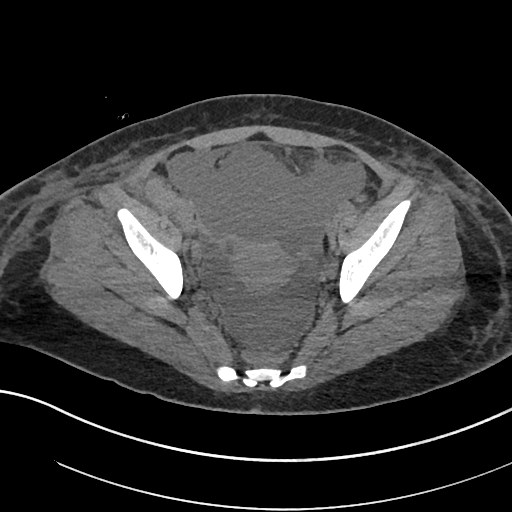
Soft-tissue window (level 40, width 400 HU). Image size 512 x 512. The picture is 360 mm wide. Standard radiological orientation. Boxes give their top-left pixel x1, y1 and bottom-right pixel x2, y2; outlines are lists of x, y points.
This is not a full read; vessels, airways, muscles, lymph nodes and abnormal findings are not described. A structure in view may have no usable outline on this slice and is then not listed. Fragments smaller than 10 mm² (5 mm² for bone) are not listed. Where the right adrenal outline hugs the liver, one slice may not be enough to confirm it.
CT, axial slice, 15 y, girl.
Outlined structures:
Gonads at x1=145 y1=174 x2=178 y2=211; x1=356 y1=193 x2=367 y2=201. The small bowel is at outline [183, 199, 190, 205, 193, 211, 195, 230, 199, 240, 200, 279, 198, 282, 192, 279, 186, 270, 182, 255, 184, 241, 173, 220, 174, 212, 178, 204]. Uterus with cervix: outline [229, 235, 250, 241, 274, 241, 286, 252, 300, 254, 304, 259, 283, 287, 268, 295, 258, 296, 248, 291, 237, 277, 232, 260, 222, 242]. Rectum at x1=240 y1=349 x2=289 y2=368. Bone: outline [123, 208, 156, 241, 177, 256, 182, 270, 182, 287, 177, 297, 173, 298, 163, 288, 155, 276, 133, 252, 118, 217, 118, 212]; x1=218 y1=367 x2=239 y2=381; outline [299, 366, 303, 366, 305, 368, 304, 375, 302, 377, 294, 377, 288, 379, 282, 384, 275, 387, 270, 384, 268, 379, 256, 379, 256, 383, 253, 386, 249, 386, 243, 381, 244, 378, 246, 379, 248, 377, 246, 373, 248, 370, 278, 370, 279, 376, 283, 377, 287, 376, 293, 368]; outline [405, 200, 409, 201, 409, 205, 394, 242, 370, 272, 357, 293, 349, 301, 345, 302, 340, 295, 339, 289, 344, 259, 348, 254, 361, 247, 390, 212]. Body surface (skin): outline [232, 94, 287, 94, 348, 106, 382, 118, 452, 158, 510, 210, 510, 358, 422, 395, 365, 409, 323, 415, 248, 415, 163, 401, 85, 373, 34, 349, 1, 343, 0, 193, 127, 124, 194, 102].